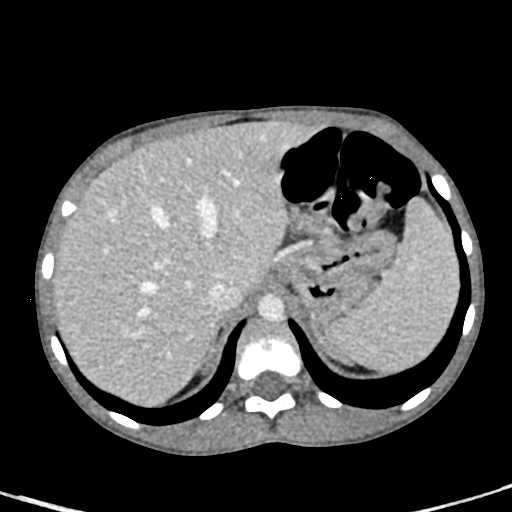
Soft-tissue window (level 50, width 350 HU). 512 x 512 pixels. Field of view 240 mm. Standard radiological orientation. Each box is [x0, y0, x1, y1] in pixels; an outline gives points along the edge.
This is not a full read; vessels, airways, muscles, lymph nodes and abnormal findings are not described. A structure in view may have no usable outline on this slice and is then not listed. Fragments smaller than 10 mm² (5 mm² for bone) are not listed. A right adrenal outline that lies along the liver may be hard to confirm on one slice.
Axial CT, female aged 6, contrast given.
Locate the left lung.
Outline 435,195 450,208 459,229 461,249 469,274 469,304 463,316 457,344 443,370 426,387 400,403 386,407 363,407 341,401 314,380 302,358 300,344 291,323 303,333 317,359 332,374 346,380 383,380 425,362 448,332 462,288 454,231.
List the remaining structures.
Liver: outline 254,121 322,124 285,145 277,157 275,185 285,215 285,229 265,279 247,298 214,322 207,346 193,373 165,401 152,407 143,406 96,386 80,370 70,353 58,325 53,300 54,267 62,236 74,210 106,166 141,146 193,130
Right lung: outline 240,324 239,334 235,340 233,367 225,386 208,407 197,415 182,421 159,425 143,423 123,413 113,411 94,398 76,374 77,371 101,392 137,408 158,410 173,406 195,396 212,381 222,361 228,339
Right adrenal: outline 220,320 224,320 221,322 219,327 212,365 208,373 202,374 200,372 200,367 212,340 215,327
Vertebral canal: [253, 370, 285, 398]
Stomach: outline 294,209 345,238 385,227 396,239 395,256 380,278 354,304 321,328 276,271 276,264 283,257 316,245 309,236 291,237 289,219
Large bowel: outline 328,125 373,132 400,148 420,166 424,180 422,192 411,196 401,209 388,210 375,227 352,234 340,231 299,205 286,203 280,195 277,180 282,151 289,144
Left adrenal: outline 311,322 314,324 318,332 328,342 353,362 353,365 347,365 334,359 322,348 314,335 310,325
Spleen: outline 417,196 431,205 451,241 459,276 457,298 445,330 423,358 397,371 380,371 358,362 340,349 327,337 325,328 358,304 389,272 402,246 408,201
Bone: [42, 254, 53, 278]; [51, 336, 65, 364]; [62, 201, 75, 215]; [110, 412, 138, 428]; [200, 403, 222, 419]; [239, 339, 299, 379]; outline 284,394 290,395 294,401 293,406 290,408 278,410 272,417 270,417 263,411 248,411 246,409 245,402 252,396 257,396 266,401 272,402; [319, 393, 340, 407]; [402, 389, 429, 409]; [432, 175, 450, 199]; [462, 231, 472, 254]; [463, 305, 474, 334]
Body surface (skin): outline 288,105 354,107 389,116 425,147 451,179 475,235 481,268 479,326 459,372 444,394 420,416 385,435 360,443 324,447 273,443 220,455 186,456 157,451 112,432 95,420 67,390 53,370 40,338 34,295 35,267 42,235 60,191 77,167 99,145 133,126 193,112